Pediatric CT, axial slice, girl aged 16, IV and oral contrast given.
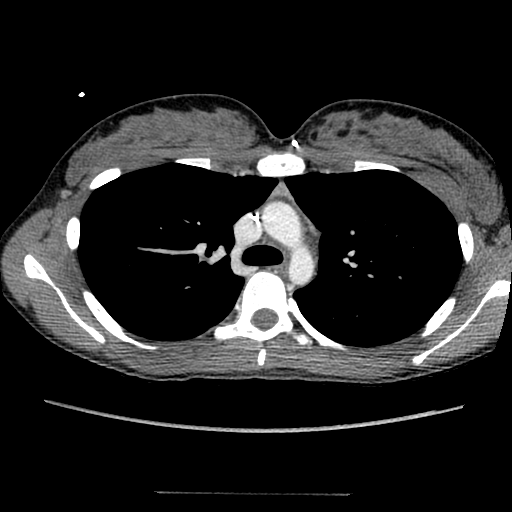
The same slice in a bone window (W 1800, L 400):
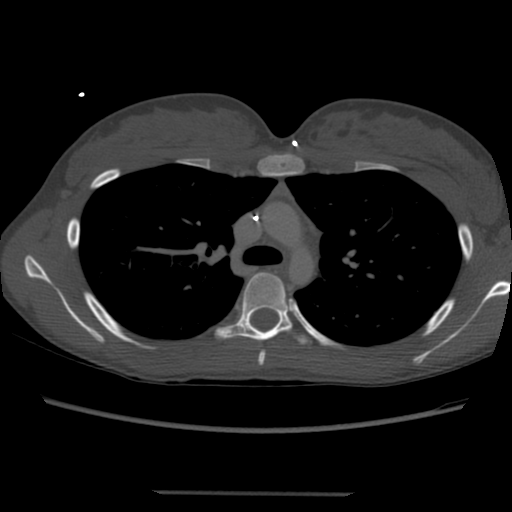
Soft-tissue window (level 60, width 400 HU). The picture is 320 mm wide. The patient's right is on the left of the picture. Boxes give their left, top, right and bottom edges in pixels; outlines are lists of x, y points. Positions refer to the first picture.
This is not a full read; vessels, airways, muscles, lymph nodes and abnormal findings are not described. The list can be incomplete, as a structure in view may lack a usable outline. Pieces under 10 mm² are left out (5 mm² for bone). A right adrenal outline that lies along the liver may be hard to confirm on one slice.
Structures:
Right breast at outline (200, 94) (227, 96) (246, 105) (265, 129) (263, 141) (256, 147) (241, 151) (191, 146) (133, 149) (105, 157) (73, 187) (63, 187) (58, 183) (56, 170) (63, 156) (82, 136) (110, 116) (156, 98). The right lung is at outline (164, 164) (194, 166) (232, 178) (256, 176) (271, 180) (269, 194) (232, 223) (233, 242) (228, 248) (220, 243) (209, 250) (206, 241) (199, 241) (189, 249) (135, 247) (138, 252) (168, 256) (194, 254) (198, 265) (213, 266) (227, 257) (231, 272) (243, 280) (227, 314) (204, 331) (184, 339) (146, 337) (117, 321) (88, 284) (78, 253) (80, 219) (90, 197) (105, 184) (125, 174). Vertebral canal at left=252, top=308, right=276, bottom=329. The esophagus is at left=272, top=265, right=287, bottom=276. The left lung is at outline (365, 170) (395, 172) (434, 196) (455, 223) (461, 262) (447, 296) (421, 326) (388, 343) (349, 345) (319, 331) (304, 316) (294, 296) (297, 290) (322, 276) (318, 264) (323, 232) (298, 204) (286, 179) (307, 174) (352, 174) with a hole (349, 249) (356, 251) (352, 259) (360, 264) (355, 269) (341, 261). Left breast: outline (362, 99) (394, 102) (428, 112) (471, 136) (491, 158) (501, 178) (506, 201) (501, 220) (492, 226) (477, 222) (456, 181) (429, 163) (390, 153) (325, 149) (311, 145) (301, 137) (303, 124) (320, 109) (336, 102). The bone is at outline (28, 254) (32, 256) (44, 269) (52, 283) (62, 293) (67, 303) (77, 316) (103, 337) (103, 342) (100, 342) (95, 339) (69, 314) (62, 303) (62, 300) (57, 291) (50, 284) (39, 278) (31, 278) (26, 274) (24, 267) (24, 258); left=66, top=217, right=79, bottom=248; outline (84, 292) (90, 293) (95, 298) (127, 337) (140, 344) (150, 346) (153, 348) (151, 349) (141, 347) (134, 343) (124, 341) (108, 331) (98, 321) (88, 307) (84, 298); outline (112, 168) (117, 168) (119, 170) (120, 173) (117, 177) (95, 188) (90, 187) (92, 180) (98, 174); left=177, top=158, right=210, bottom=168; outline (258, 272) (267, 272) (278, 276) (285, 285) (283, 294) (285, 299) (287, 301) (292, 299) (301, 315) (315, 330) (342, 348) (322, 345) (306, 331) (289, 310) (287, 314) (292, 323) (289, 332) (281, 331) (273, 337) (261, 341) (243, 336) (218, 338) (215, 335) (218, 327) (234, 324) (238, 320) (246, 285) (249, 279) with a hole (263, 307) (274, 310) (279, 318) (273, 327) (265, 331) (259, 330) (250, 322) (252, 314); left=257, top=349, right=265, bottom=365; left=258, top=153, right=304, bottom=176; left=296, top=335, right=307, bottom=343; left=354, top=161, right=397, bottom=170; outline (498, 280) (505, 280) (509, 282) (509, 290) (506, 295) (494, 296) (487, 300) (474, 317) (458, 334) (449, 341) (434, 349) (420, 363) (417, 364) (413, 361) (414, 357) (436, 346) (463, 325) (476, 310) (490, 287); outline (452, 298) (454, 300) (454, 304) (452, 310) (446, 318) (432, 332) (427, 335) (423, 335) (429, 320) (447, 300); left=458, top=223, right=473, bottom=260. Body surface (skin) at outline (190, 93) (233, 98) (250, 108) (272, 132) (280, 136) (292, 133) (328, 104) (367, 98) (427, 110) (474, 138) (498, 168) (510, 214) (510, 299) (492, 349) (480, 359) (455, 369) (391, 385) (335, 385) (299, 379) (157, 383) (109, 371) (40, 334) (1, 292) (1, 232) (35, 196) (63, 154) (96, 123) (139, 102).